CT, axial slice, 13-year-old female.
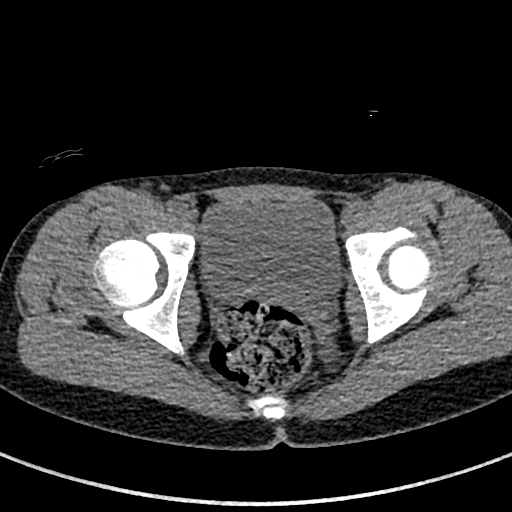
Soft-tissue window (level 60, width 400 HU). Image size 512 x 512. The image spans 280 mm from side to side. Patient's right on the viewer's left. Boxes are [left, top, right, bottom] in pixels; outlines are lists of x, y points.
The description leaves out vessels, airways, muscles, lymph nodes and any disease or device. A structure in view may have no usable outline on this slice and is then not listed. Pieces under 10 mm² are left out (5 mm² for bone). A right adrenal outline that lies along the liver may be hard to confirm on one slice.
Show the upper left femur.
Outline 405,244 413,244 418,246 428,255 430,259 431,270 429,277 426,282 416,288 405,288 396,285 392,281 389,274 389,259 392,252 399,246.
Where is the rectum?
Outline 248,296 285,302 298,309 309,325 313,341 309,366 296,383 281,391 255,394 235,389 215,377 208,366 206,348 212,311 220,304.
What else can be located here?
- Upper right femur: outline 121,239 136,239 145,243 157,260 154,277 155,292 148,299 132,305 120,305 110,301 100,290 94,278 94,265 100,251 108,244
- Bladder: outline 289,200 319,201 331,210 341,272 338,285 326,287 277,276 209,277 205,274 200,259 200,223 204,210 210,204
- Uterus with cervix: outline 268,278 290,280 328,290 336,298 336,308 331,313 316,314 296,303 264,293 248,292 214,301 209,300 204,292 204,283 206,281
- Large bowel: outline 319,320 323,322 338,320 342,324 341,332 330,347 324,347 318,341 314,333 313,325
- Remaining bones: outline 158,232 183,233 190,235 194,240 194,250 187,264 187,274 177,305 177,334 183,352 169,349 131,326 123,318 125,311 147,306 159,298 168,284 166,259 146,239 150,234; [250, 397, 282, 409]; [263, 406, 284, 418]; outline 398,227 403,227 414,235 397,241 385,250 376,270 381,281 395,292 410,294 425,288 425,295 417,311 407,321 379,339 369,342 364,301 352,272 346,241 357,234 387,232
- Body surface (skin): outline 246,166 340,174 423,174 479,194 510,212 510,397 428,427 370,441 319,448 221,451 156,443 95,429 52,415 1,392 1,258 33,216 58,200 113,180